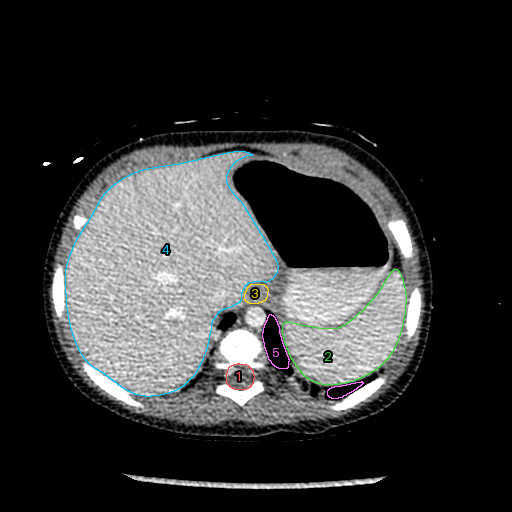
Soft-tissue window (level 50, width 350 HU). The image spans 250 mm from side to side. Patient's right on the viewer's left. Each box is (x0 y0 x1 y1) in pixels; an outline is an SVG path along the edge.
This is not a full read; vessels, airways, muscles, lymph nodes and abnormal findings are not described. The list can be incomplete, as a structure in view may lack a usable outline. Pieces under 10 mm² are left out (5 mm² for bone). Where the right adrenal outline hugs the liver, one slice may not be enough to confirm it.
Pediatric CT, axial slice, male under 2 years old, with intravenous and oral contrast.
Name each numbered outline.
1: spinal canal
2: spleen
3: esophagus
4: liver
5: left lung
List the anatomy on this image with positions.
| Structure | Location |
|---|---|
| Spinal canal | outline M237 363L246 364L253 370V383L250 387L246 389H234L230 387L226 382V372L228 367Z |
| Right lung | (222 314 233 327) |
| Left lung | outline M269 314L275 317L279 326L281 339L289 359L287 368H278L274 366L267 356L262 338V332L264 324Z; (327 381 363 398); 3.1 cm² |
| Esophagus | (244 284 268 303) |
| Liver | outline M233 151L252 155L232 165L226 176L227 184L273 253L277 272L269 281L249 282L241 293V300L216 315L211 323L203 359L184 385L160 395L132 393L91 366L75 343L65 293V269L74 242L103 194L122 178L147 168Z; 82.0 cm² |
| Spleen | outline M393 269H397L403 279L406 303L401 333L389 357L370 373L345 383L321 384L304 376L288 353L282 324L288 321L319 328H337L366 306Z; 17.7 cm² |
| Stomach | outline M251 157L271 158L302 170L339 178L354 187L379 216L392 248L391 265L367 302L343 322L323 326L294 321L268 302L269 285L280 273L278 258L229 181L234 167Z; 42.2 cm² |
| Bones | outline M60 267L63 275L64 305L61 314L58 315L53 301L52 290L56 271Z; (74 216 86 228); outline M85 364L98 371L122 388L134 401L140 404L137 406L131 405L118 399L101 388L88 375L84 367Z; outline M236 330H245L249 332L260 343V350L252 359V361L254 363L261 364V366L251 367L248 364L239 363L234 364L230 368H223L217 366L218 364L229 363V361L220 350L221 342L229 333Z; outline M255 382H260L263 389L248 399L242 405L230 397L222 395L217 392L218 387L224 384L232 389L243 391L249 388Z; outline M380 378L383 380V382L375 391L365 399L345 409L333 408V406L341 403L357 390Z; outline M398 220H401L404 223L410 238L411 254L407 257L402 252L397 240L388 226L390 222H395Z; outline M416 289L420 296V311L415 330L409 336L407 333L408 329L406 326L407 310L411 295Z |
| Skin surface | outline M196 128H299L338 134L374 153L401 184L427 245L432 307L427 340L417 370L405 390L382 411L314 434L192 438L163 433L128 421L91 401L66 375L50 340L43 305L46 253L64 205L86 171L113 149L151 134Z |